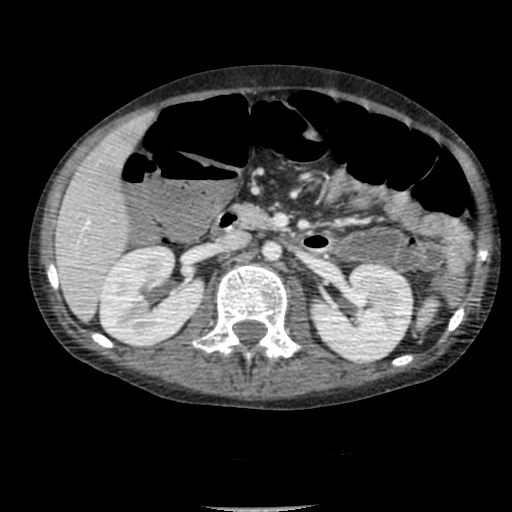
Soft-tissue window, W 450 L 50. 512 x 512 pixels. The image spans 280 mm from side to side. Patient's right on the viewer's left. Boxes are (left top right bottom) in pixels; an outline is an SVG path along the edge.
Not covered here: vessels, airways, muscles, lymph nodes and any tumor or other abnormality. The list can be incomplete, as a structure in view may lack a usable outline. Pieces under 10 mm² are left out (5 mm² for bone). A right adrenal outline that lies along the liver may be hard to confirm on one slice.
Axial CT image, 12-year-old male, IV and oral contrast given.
On this slice:
- Spinal canal: (233 319 266 343)
- Liver: outline M152 109L157 111L156 114L121 168L127 241L106 273L97 307L86 323L66 303L56 268V230L62 200L74 172L86 156L119 126Z
- Spleen: (416 295 438 331)
- Pancreas: (240 204 266 230)
- Duodenum: (214 209 238 233); (302 234 331 252)
- Small intestine: outline M338 167H343L362 184L406 190L425 209L461 219L473 234L474 253L466 268L403 272L382 263L349 262L342 248L352 234L383 227L405 230L378 205L343 199L327 202L317 193L303 195L304 188L315 176Z
- Large intestine: outline M276 88L312 90L338 96L387 112L424 130L446 145L456 157L471 187L478 216L474 218L426 207L409 187L364 182L353 176L346 164H335L327 157L314 163H295L277 150L260 144L252 150L235 195L213 217L204 234L183 243L159 240L131 247V216L123 180L124 168L160 112L168 106L219 94Z; (432 271 465 306)
- Right kidney: outline M156 245L166 246L174 255V267L169 277L171 283L198 277L203 283L202 297L194 312L169 338L150 345L127 343L110 335L100 322L104 282L113 265L126 252Z
- Left kidney: outline M364 263L401 274L411 289L412 310L403 335L390 351L370 362H356L335 353L323 342L312 322L310 308L314 298L336 302L348 300L350 272Z
- Skeleton: (48 264 58 287); (92 334 112 347); outline M248 265L274 273L285 290L283 328L288 337L299 346L287 357L266 354L268 349L261 345L260 341L268 329L263 322L249 318L241 319L232 325L238 342L230 345L227 353L218 349L208 352L192 343L194 341L208 347L216 345V340L212 337L202 338L211 332L218 322L219 285L232 270Z; (393 356 411 365); (449 309 463 330); (479 251 487 259)
- Outer skin contour: outline M254 64L327 68L387 86L445 123L467 145L483 168L495 201L501 235L497 289L487 318L475 339L449 368L435 377L376 396L308 409L269 410L184 403L149 393L80 361L59 343L44 321L30 284L28 244L38 200L62 156L95 124L150 90L198 72Z